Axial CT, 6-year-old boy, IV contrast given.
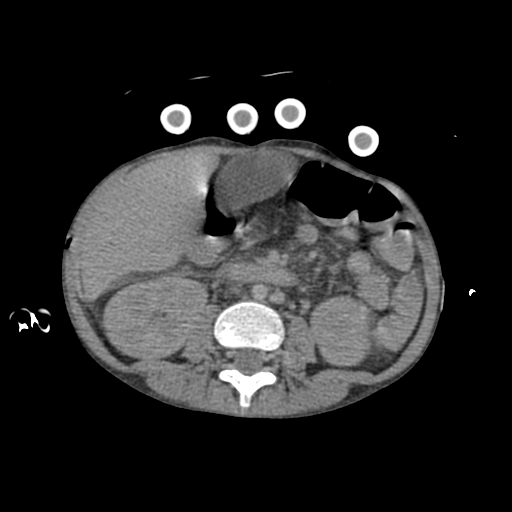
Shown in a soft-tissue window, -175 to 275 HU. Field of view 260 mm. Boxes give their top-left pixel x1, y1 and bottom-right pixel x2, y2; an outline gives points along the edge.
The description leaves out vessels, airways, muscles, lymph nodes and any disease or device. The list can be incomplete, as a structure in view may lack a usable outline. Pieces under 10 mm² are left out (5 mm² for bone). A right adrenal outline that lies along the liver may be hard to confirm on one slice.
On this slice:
| Label | Position |
|---|---|
| Liver | outline [194, 152, 211, 153, 218, 159, 207, 177, 205, 194, 177, 258, 161, 269, 134, 269, 117, 275, 88, 299, 79, 247, 99, 203, 119, 181, 138, 168] |
| Gallbladder | outline [256, 150, 286, 152, 296, 159, 297, 167, 290, 179, 273, 194, 237, 210, 224, 208, 215, 191, 219, 173, 233, 158] |
| Duodenum | x1=225 y1=260 x2=298 y2=286 |
| Small bowel | x1=296 y1=223 x2=318 y2=243; x1=332 y1=226 x2=359 y2=240; outline [357, 250, 365, 251, 371, 256, 371, 260, 379, 267, 383, 276, 390, 285, 387, 305, 377, 313, 374, 313, 363, 301, 360, 295, 359, 286, 349, 266, 348, 258]; x1=372 y1=219 x2=417 y2=271 |
| Large bowel | outline [211, 180, 213, 181, 213, 194, 217, 203, 225, 212, 241, 214, 243, 228, 225, 257, 217, 265, 203, 267, 187, 258, 185, 248, 198, 217, 208, 183]; outline [309, 158, 324, 160, 384, 184, 403, 202, 402, 214, 394, 223, 374, 233, 354, 224, 331, 227, 322, 225, 283, 198, 289, 183]; outline [415, 269, 421, 272, 423, 279, 424, 295, 421, 310, 407, 340, 397, 351, 390, 353, 374, 342, 372, 337, 373, 329, 390, 309, 395, 284, 402, 276] |
| Right kidney | outline [162, 277, 182, 277, 202, 284, 206, 294, 205, 304, 188, 337, 176, 351, 155, 359, 136, 357, 110, 340, 105, 329, 104, 311, 110, 299, 124, 288] |
| Left kidney | outline [346, 296, 356, 301, 363, 310, 369, 328, 369, 342, 365, 353, 357, 362, 338, 365, 327, 360, 321, 353, 312, 330, 311, 317, 320, 303, 332, 298] |
| Bone | outline [242, 302, 260, 304, 269, 308, 277, 315, 282, 330, 281, 340, 277, 347, 273, 349, 262, 349, 253, 346, 231, 347, 223, 345, 218, 340, 214, 331, 219, 316, 228, 308]; outline [227, 369, 235, 369, 245, 376, 251, 376, 258, 372, 267, 371, 274, 375, 275, 380, 270, 384, 264, 384, 260, 386, 249, 397, 248, 405, 242, 406, 240, 404, 239, 391, 229, 381, 220, 378, 220, 373] |
| Body surface (skin) | outline [204, 137, 221, 137, 251, 147, 273, 139, 313, 142, 342, 160, 352, 161, 357, 169, 393, 183, 420, 206, 439, 256, 443, 303, 426, 349, 405, 374, 358, 401, 324, 413, 294, 418, 236, 417, 185, 409, 154, 399, 115, 377, 90, 356, 72, 328, 62, 290, 62, 258, 68, 231, 78, 208, 106, 175, 125, 162, 156, 148, 174, 147] |